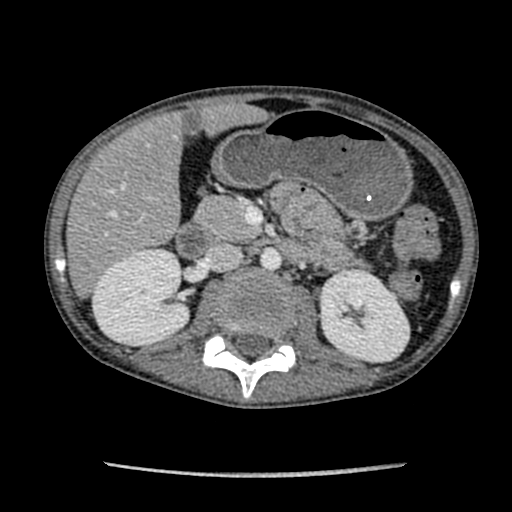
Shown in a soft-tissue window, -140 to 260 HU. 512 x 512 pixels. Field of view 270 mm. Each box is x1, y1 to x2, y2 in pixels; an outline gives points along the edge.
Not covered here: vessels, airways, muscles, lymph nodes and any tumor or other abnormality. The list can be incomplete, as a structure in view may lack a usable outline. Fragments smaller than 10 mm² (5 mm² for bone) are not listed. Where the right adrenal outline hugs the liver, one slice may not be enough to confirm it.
Axial CT image, 12-year-old male, contrast-enhanced.
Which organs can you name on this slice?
Liver, right kidney, duodenum, gallbladder, pancreas, stomach, small bowel, left kidney and large bowel.
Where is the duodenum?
At x1=176 y1=221 x2=210 y2=258; outline [262, 238, 275, 238, 289, 242, 298, 247, 302, 251, 304, 257, 299, 261, 289, 262, 283, 256, 279, 249, 272, 243, 266, 244, 257, 253, 250, 254, 247, 251, 248, 247, 257, 240].
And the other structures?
Liver: outline [175, 109, 180, 110, 180, 214, 173, 236, 165, 242, 133, 249, 116, 257, 100, 271, 89, 295, 79, 298, 68, 272, 66, 224, 80, 179, 93, 159, 114, 138, 151, 116]; x1=202 y1=104 x2=269 y2=137
Right kidney: outline [151, 248, 166, 250, 177, 259, 180, 284, 174, 298, 187, 307, 189, 318, 177, 332, 156, 343, 144, 346, 121, 344, 109, 338, 98, 326, 92, 309, 92, 295, 101, 275, 111, 264, 128, 254]
Gallbladder: x1=181 y1=109 x2=203 y2=139
Pancreas: x1=193 y1=194 x2=261 y2=244; x1=347 y1=257 x2=373 y2=270
Stomach: outline [304, 107, 321, 107, 345, 114, 377, 128, 397, 144, 412, 172, 409, 199, 398, 212, 377, 220, 353, 218, 342, 212, 320, 189, 298, 179, 278, 178, 266, 187, 242, 188, 228, 185, 214, 174, 211, 168, 214, 150, 228, 136, 258, 128, 280, 114]
Small bowel: outline [286, 180, 315, 189, 340, 215, 345, 226, 347, 242, 354, 254, 342, 267, 331, 270, 306, 261, 305, 252, 290, 238, 272, 213, 270, 190, 276, 183]
Left kidney: outline [347, 270, 362, 270, 377, 277, 405, 314, 410, 327, 409, 339, 404, 350, 394, 359, 384, 362, 358, 359, 326, 338, 321, 326, 321, 291, 332, 276]
Large bowel: outline [414, 203, 423, 204, 434, 213, 440, 239, 440, 253, 433, 260, 412, 258, 407, 262, 409, 270, 418, 270, 422, 275, 418, 297, 413, 302, 408, 302, 396, 294, 389, 283, 389, 277, 396, 267, 393, 253, 396, 221, 400, 213]
Bone: x1=56 y1=260 x2=64 y2=270; outline [215, 336, 219, 336, 223, 340, 225, 346, 223, 351, 228, 351, 249, 365, 262, 359, 269, 358, 274, 353, 280, 353, 279, 348, 283, 345, 288, 345, 292, 348, 295, 358, 294, 362, 287, 371, 271, 370, 262, 374, 258, 378, 250, 394, 245, 397, 240, 379, 233, 371, 221, 367, 212, 367, 206, 365, 203, 361, 206, 343]; x1=451 y1=281 x2=459 y2=295
Body surface (skin): outline [239, 85, 306, 86, 367, 100, 399, 116, 429, 137, 449, 157, 463, 178, 473, 203, 479, 240, 471, 297, 463, 318, 447, 343, 422, 369, 402, 383, 378, 393, 315, 405, 276, 409, 228, 407, 159, 387, 100, 362, 77, 342, 61, 318, 46, 278, 43, 241, 50, 200, 70, 161, 104, 129, 144, 106, 193, 90]